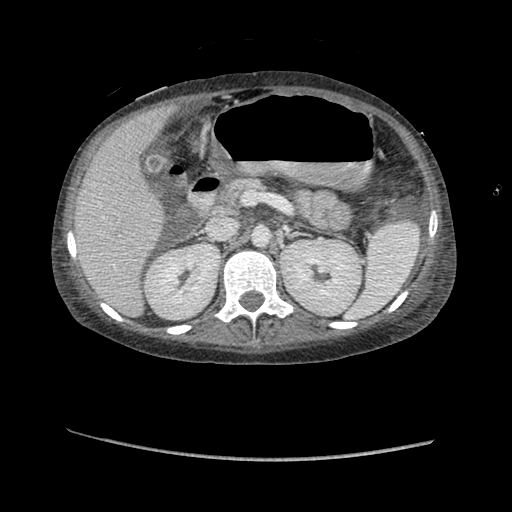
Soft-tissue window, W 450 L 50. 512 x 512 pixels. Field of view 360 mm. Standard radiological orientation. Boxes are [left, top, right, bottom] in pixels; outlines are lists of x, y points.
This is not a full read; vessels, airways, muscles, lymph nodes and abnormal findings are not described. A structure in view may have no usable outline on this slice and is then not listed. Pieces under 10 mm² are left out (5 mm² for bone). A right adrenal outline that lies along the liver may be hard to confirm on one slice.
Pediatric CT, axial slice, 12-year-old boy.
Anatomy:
[{"structure": "liver", "location": ["outline 164,105 172,105 175,111 139,155 139,168 163,208 165,233 145,259 139,275 144,312 140,317 129,318 105,301 83,273 75,236 76,203 89,164 109,135 132,116"]},
{"structure": "right kidney", "location": ["outline 200,242 211,243 217,246 220,252 216,287 209,303 198,314 185,320 174,321 159,317 150,307 143,290 143,280 148,267 161,254"]},
{"structure": "gallbladder", "location": ["[145, 154, 162, 171]"]},
{"structure": "large intestine", "location": ["[164, 162, 187, 188]"]},
{"structure": "duodenum", "location": ["[187, 173, 222, 216]"]},
{"structure": "stomach", "location": ["outline 277,91 329,98 370,115 375,131 375,160 362,189 348,191 302,184 280,175 225,176 208,164 211,125 215,115 228,106"]},
{"structure": "pancreas", "location": ["outline 248,177 259,180 265,187 262,190 254,188 244,190 237,198 235,207 224,205 221,202 219,195 222,187 232,180"]},
{"structure": "spinal canal", "location": ["[239, 292, 263, 309]"]},
{"structure": "left kidney", "location": ["outline 311,238 342,240 355,250 361,263 362,275 357,294 343,312 334,316 320,316 309,311 284,285 280,270 282,250 291,242"]},
{"structure": "left adrenal gland", "location": ["outline 284,224 288,225 293,231 306,232 313,236 299,235 292,238 286,237 282,228 282,225"]},
{"structure": "small intestine", "location": ["[290, 188, 352, 230]"]},
{"structure": "spleen", "location": ["outline 396,221 416,222 419,229 417,256 405,282 398,293 375,312 361,318 345,318 343,316 364,290 366,253 372,235 379,228"]},
{"structure": "bones", "location": ["[67, 232, 76, 256]", "[101, 303, 121, 320]", "[167, 325, 190, 334]", "outline 244,251 263,254 272,263 276,272 276,292 283,301 292,306 291,312 283,317 275,313 261,312 254,320 247,314 238,314 229,321 224,321 216,315 226,302 225,264 235,254 with a hole 254,288 260,291 265,299 257,310 248,312 240,305 238,299 245,291", "[330, 321, 356, 329]", "[389, 292, 407, 311]", "[429, 211, 437, 236]"]},
{"structure": "skin surface", "location": ["outline 264,70 309,72 360,88 393,107 421,134 445,183 455,237 455,277 439,312 424,328 390,345 329,361 285,365 196,363 158,357 122,345 81,324 58,291 50,251 60,189 80,145 109,115 148,92 187,80"]}]